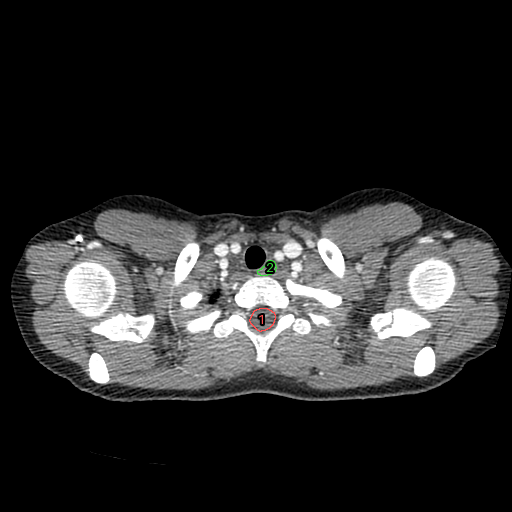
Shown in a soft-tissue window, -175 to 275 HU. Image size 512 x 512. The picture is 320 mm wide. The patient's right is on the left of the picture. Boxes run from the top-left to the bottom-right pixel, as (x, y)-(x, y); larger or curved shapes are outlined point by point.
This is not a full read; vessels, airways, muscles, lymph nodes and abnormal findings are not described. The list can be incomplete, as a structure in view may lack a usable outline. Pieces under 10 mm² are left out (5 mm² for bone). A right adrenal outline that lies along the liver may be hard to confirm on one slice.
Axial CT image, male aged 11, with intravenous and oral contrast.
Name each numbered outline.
1: vertebral canal
2: esophagus
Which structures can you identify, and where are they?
[{"structure": "vertebral canal", "location": ["(249, 308)-(275, 331)"]},
{"structure": "esophagus", "location": ["(257, 260)-(276, 275)"]},
{"structure": "bone", "location": ["(64, 261)-(115, 316)", "(88, 353)-(109, 383)", "(91, 313)-(154, 342)", "outline (189, 243) (195, 243) (198, 246) (199, 253) (196, 262) (186, 277) (177, 285) (174, 285) (174, 272) (176, 261) (180, 252)", "(180, 291)-(201, 308)", "outline (216, 310) (219, 312) (219, 315) (213, 321) (209, 329) (192, 332) (187, 328) (187, 323) (189, 321) (207, 315)", "outline (235, 313) (243, 314) (242, 316) (244, 317) (248, 329) (256, 335) (265, 336) (276, 327) (280, 317) (287, 314) (292, 314) (295, 319) (300, 318) (306, 320) (310, 325) (310, 330) (307, 333) (301, 334) (293, 328) (292, 324) (282, 330) (269, 345) (265, 354) (265, 361) (259, 361) (256, 358) (258, 356) (254, 343) (243, 331) (234, 328) (227, 336) (217, 337) (214, 334) (214, 328) (216, 324) (227, 320)", "(235, 277)-(288, 308)", "outline (288, 279) (290, 279) (294, 283) (303, 286) (327, 290) (333, 294) (340, 296) (341, 303) (335, 307) (330, 308) (323, 305) (314, 297) (298, 294) (294, 295) (286, 287) (286, 280)", "(309, 313)-(330, 325)", "(317, 238)-(344, 277)", "(371, 308)-(430, 339)", "(408, 258)-(455, 310)", "(413, 346)-(435, 375)"]},
{"structure": "body surface (skin)", "location": ["outline (370, 188) (402, 192) (480, 228) (510, 263) (510, 297) (494, 343) (437, 387) (410, 395) (336, 401) (308, 401) (270, 393) (249, 393) (205, 401) (114, 401) (88, 393) (52, 372) (34, 356) (20, 332) (12, 305) (11, 283) (24, 249) (48, 226) (107, 200) (123, 195) (146, 195) (197, 213) (263, 216) (314, 209) (352, 192)"]}]